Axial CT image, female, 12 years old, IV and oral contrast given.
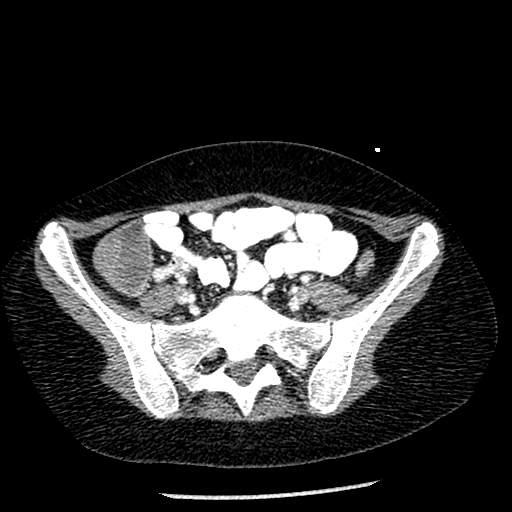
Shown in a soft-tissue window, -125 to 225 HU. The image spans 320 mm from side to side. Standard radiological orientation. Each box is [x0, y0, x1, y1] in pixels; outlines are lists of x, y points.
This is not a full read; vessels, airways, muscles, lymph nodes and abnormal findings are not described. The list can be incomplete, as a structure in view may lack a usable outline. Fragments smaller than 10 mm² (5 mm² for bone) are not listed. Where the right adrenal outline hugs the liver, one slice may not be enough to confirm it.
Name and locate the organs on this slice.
- Large bowel: outline 136,218 141,218 149,240 152,267 143,292 137,297 131,297 114,290 98,275 92,265 92,252 98,241 108,232; [354, 248, 375, 277]; area 15.4 cm²
- Small bowel: outline 160,210 178,213 178,224 184,236 181,242 183,245 206,256 217,253 222,257 229,275 228,286 223,288 217,283 202,285 194,270 186,275 175,272 170,278 160,283 152,281 153,268 166,264 171,254 159,248 148,235 143,215; outline 243,205 254,208 280,205 294,213 325,214 338,230 356,235 355,258 336,276 301,271 272,279 256,292 235,291 232,289 236,274 235,253 224,244 211,240 209,229 198,231 188,215 203,211 212,213 216,218 225,210 234,212; area 48.0 cm²
- Bone: outline 52,222 65,233 81,274 99,299 124,319 151,325 202,322 228,297 247,296 291,320 318,324 329,320 331,336 335,321 360,312 387,287 404,260 414,231 425,222 436,231 438,252 370,326 356,353 349,386 332,411 322,413 310,403 308,396 308,381 327,351 332,340 330,337 306,356 304,367 280,357 267,343 261,344 249,358 231,360 226,350 219,346 202,356 194,365 195,369 205,376 224,365 223,372 242,387 249,385 267,364 276,371 280,382 262,386 247,414 229,392 206,388 190,390 157,356 177,395 177,408 158,417 148,409 135,389 125,354 115,336 97,312 53,268 40,248 45,237 43,232
- Body surface (skin): outline 239,140 281,140 338,152 413,190 447,219 487,286 497,321 497,336 489,359 469,395 454,411 412,435 365,453 306,465 263,469 209,469 136,464 112,459 86,446 55,413 32,379 14,338 1,297 3,267 33,224 54,206 162,156 197,146